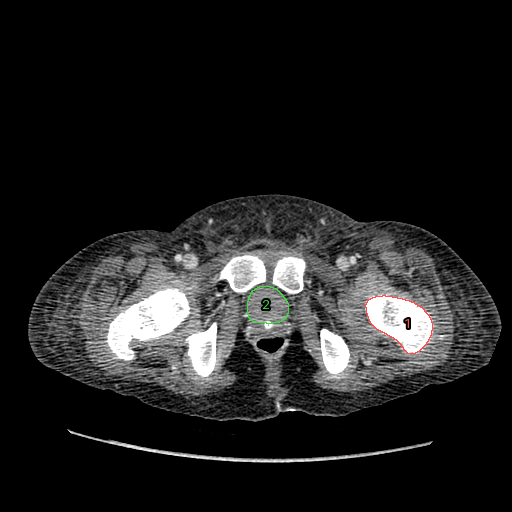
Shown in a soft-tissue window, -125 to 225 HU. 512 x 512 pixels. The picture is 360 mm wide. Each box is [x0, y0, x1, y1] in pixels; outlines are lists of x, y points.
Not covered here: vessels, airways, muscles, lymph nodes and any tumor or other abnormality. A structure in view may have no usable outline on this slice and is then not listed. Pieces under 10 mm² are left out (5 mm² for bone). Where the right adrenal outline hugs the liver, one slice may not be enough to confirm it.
Pediatric CT, axial slice, boy aged 12.
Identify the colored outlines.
1: left proximal femur
2: urinary bladder
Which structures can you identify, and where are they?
Right proximal femur at outline 168,289 179,291 188,301 188,312 182,322 170,331 156,337 148,339 132,337 127,344 127,348 134,353 130,360 116,354 108,343 108,328 112,320 130,306; 15.6 cm². Urinary bladder at outline 259,286 273,287 277,289 286,299 288,303 288,313 284,319 279,322 266,323 255,322 248,317 248,297 251,291; 6.5 cm². Rectum at outline 264,335 280,335 286,337 288,340 287,346 279,363 279,380 276,382 270,382 266,379 264,361 252,345 253,340 255,338; 5.3 cm². Left proximal femur: outline 382,295 414,302 429,315 432,322 431,335 419,351 407,353 395,339 376,329 370,323 365,304 368,299; 13.0 cm². Other bones: outline 213,324 215,324 216,326 216,363 209,374 206,376 201,376 193,368 191,359 187,354 189,349 189,342 187,338 192,334 206,331; outline 246,255 255,256 262,261 265,268 265,280 254,284 245,291 238,292 230,286 228,280 225,277 221,277 221,273 226,265 233,258; outline 285,257 299,258 304,263 304,268 302,272 303,287 300,291 296,293 288,292 273,283 274,270 278,262; outline 323,329 339,336 347,346 349,352 347,365 340,372 335,374 328,371 323,362 320,344 320,332. Skin surface: outline 263,194 306,198 363,222 389,220 411,224 441,239 478,277 497,309 499,332 486,362 451,381 429,385 346,415 288,411 259,421 220,421 165,411 128,395 90,387 54,371 36,357 28,337 32,306 47,280 80,250 112,234 132,230 169,230 217,202.